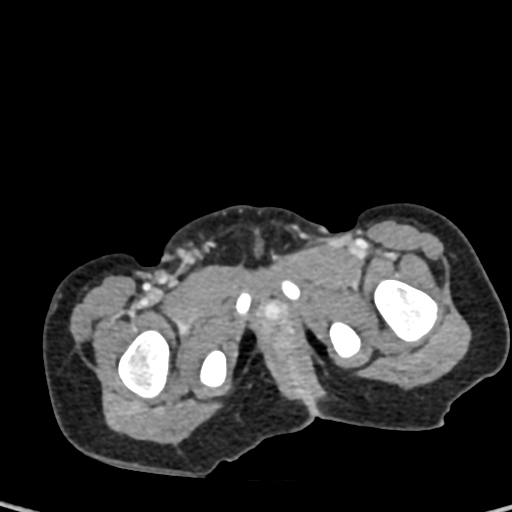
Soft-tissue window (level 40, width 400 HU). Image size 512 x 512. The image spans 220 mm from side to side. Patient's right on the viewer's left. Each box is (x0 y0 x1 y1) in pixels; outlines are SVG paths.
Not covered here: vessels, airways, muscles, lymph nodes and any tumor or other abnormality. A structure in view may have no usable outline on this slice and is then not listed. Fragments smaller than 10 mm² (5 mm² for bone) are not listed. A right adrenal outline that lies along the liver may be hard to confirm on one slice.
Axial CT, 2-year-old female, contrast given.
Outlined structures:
Right proximal femur: outline M147 330L158 332L167 341L169 346L168 368L162 388L154 395L140 396L130 391L121 381L118 375V365L120 358L134 339Z
Left proximal femur: outline M387 279L417 288L431 297L437 304V312L432 327L416 341H407L398 336L376 306L374 291L380 282Z
Other bones: outline M216 350L220 351L225 357V377L224 380L218 386H209L201 380L200 373L205 359L210 353Z; (236 293 250 313); (282 281 299 299); outline M336 322H340L348 326L359 338V349L354 354L348 357L341 356L336 351L332 343L330 337V329L332 325Z
Skin surface: outline M396 203L428 208L453 223L472 246L510 315V359L466 392L439 423L422 430H390L321 421L271 438L209 473L191 477L135 471L102 463L83 454L64 435L50 402L42 340L52 297L61 282L76 268L110 254L150 260L184 225L231 206H274L327 227L341 228L371 208Z